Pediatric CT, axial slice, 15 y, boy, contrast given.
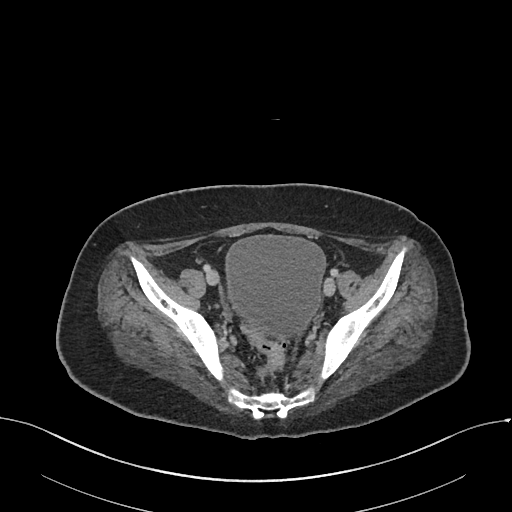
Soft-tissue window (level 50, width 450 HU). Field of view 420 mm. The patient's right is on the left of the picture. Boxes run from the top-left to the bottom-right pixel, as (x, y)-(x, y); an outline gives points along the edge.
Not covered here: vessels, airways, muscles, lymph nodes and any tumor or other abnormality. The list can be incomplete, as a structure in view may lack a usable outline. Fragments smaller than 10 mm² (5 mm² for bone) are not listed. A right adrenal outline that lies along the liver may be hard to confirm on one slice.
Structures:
| Organ or tissue | Where |
|---|---|
| Large intestine | outline (239, 324) (243, 324) (272, 341) (268, 351) (265, 354) (259, 352) (254, 346) (250, 345) (247, 342) (246, 336) (240, 330) |
| Urinary bladder | outline (253, 235) (302, 238) (316, 244) (325, 256) (319, 305) (299, 333) (284, 338) (270, 337) (246, 325) (234, 308) (227, 284) (226, 256) (236, 241) |
| Rectum | outline (279, 340) (285, 340) (287, 344) (283, 369) (281, 371) (272, 371) (265, 376) (258, 377) (255, 373) (255, 369) (258, 366) (264, 365) (267, 362) (267, 355) (273, 343) |
| Skeleton | outline (132, 258) (147, 270) (159, 288) (168, 297) (181, 306) (198, 313) (205, 320) (212, 330) (217, 344) (218, 359) (222, 369) (220, 379) (208, 369) (177, 324) (148, 299) (140, 285); outline (231, 390) (236, 390) (241, 394) (249, 397) (259, 397) (264, 394) (274, 393) (282, 394) (286, 398) (294, 398) (299, 394) (310, 390) (313, 393) (313, 398) (306, 403) (296, 405) (290, 408) (284, 417) (280, 417) (277, 414) (280, 409) (279, 407) (268, 407) (266, 409) (263, 407) (258, 407) (257, 409) (262, 412) (263, 415) (259, 418) (256, 418) (254, 417) (251, 409) (242, 408) (230, 403) (228, 400) (228, 392); outline (403, 250) (399, 276) (391, 297) (368, 322) (343, 361) (332, 373) (323, 378) (321, 375) (328, 334) (342, 317) (361, 307) (374, 295) (392, 262) |
| Outer skin contour | outline (294, 182) (345, 188) (388, 200) (412, 212) (437, 233) (453, 263) (471, 345) (467, 366) (456, 381) (364, 425) (304, 437) (244, 439) (134, 415) (89, 393) (70, 377) (56, 348) (58, 316) (78, 255) (101, 222) (131, 204) (177, 190) (221, 184) (276, 185) |